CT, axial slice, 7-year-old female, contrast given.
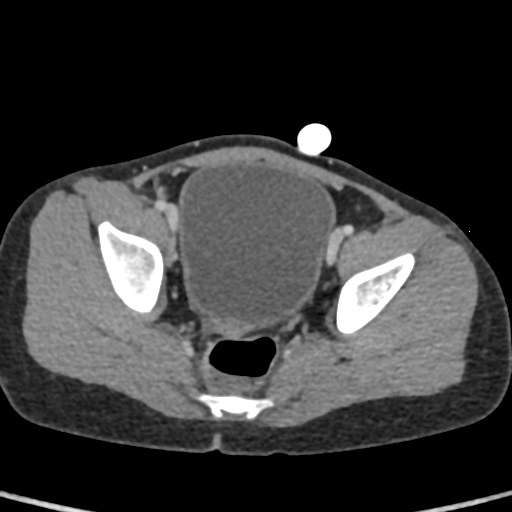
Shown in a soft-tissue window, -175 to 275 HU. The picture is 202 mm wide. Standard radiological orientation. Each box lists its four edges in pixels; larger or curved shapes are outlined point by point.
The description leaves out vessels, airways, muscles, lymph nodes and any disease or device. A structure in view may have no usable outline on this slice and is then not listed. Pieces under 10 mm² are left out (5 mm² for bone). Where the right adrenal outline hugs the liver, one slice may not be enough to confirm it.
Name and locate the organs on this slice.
Urinary bladder: outline (246, 161) (280, 166) (311, 178) (327, 192) (334, 207) (333, 222) (311, 294) (289, 316) (264, 325) (229, 323) (203, 312) (188, 294) (182, 265) (179, 197) (184, 183) (193, 173) (207, 166); about 32.7 cm² on this slice
Rectum: outline (260, 334) (269, 334) (274, 337) (279, 347) (275, 361) (263, 383) (257, 389) (245, 392) (209, 390) (201, 372) (202, 357) (208, 347) (220, 338) (247, 339); about 5.7 cm² on this slice
Uterus and cervix: left=216, top=322, right=249, bottom=336
Skeleton: outline (105, 221) (121, 232) (151, 242) (159, 250) (162, 258) (162, 278) (156, 301) (148, 312) (139, 312) (129, 307) (114, 289) (100, 247) (98, 228); outline (203, 395) (214, 397) (235, 396) (247, 400) (258, 401) (268, 400) (271, 402) (271, 404) (260, 409) (251, 418) (247, 417) (248, 413) (246, 411) (236, 413) (224, 409) (220, 410) (220, 416) (216, 416) (212, 412) (210, 406) (205, 401) (200, 399) (200, 397); outline (408, 253) (413, 257) (413, 266) (404, 282) (387, 303) (374, 317) (355, 331) (347, 334) (340, 331) (336, 318) (337, 306) (345, 283) (357, 273)
Outer skin contour: outline (224, 134) (270, 136) (307, 154) (352, 164) (452, 220) (483, 255) (510, 298) (506, 302) (511, 319) (511, 382) (507, 391) (510, 395) (480, 420) (445, 433) (341, 453) (269, 457) (178, 453) (96, 441) (37, 425) (1, 399) (4, 395) (0, 389) (0, 239) (4, 229) (1, 229) (1, 224) (35, 190) (61, 176)